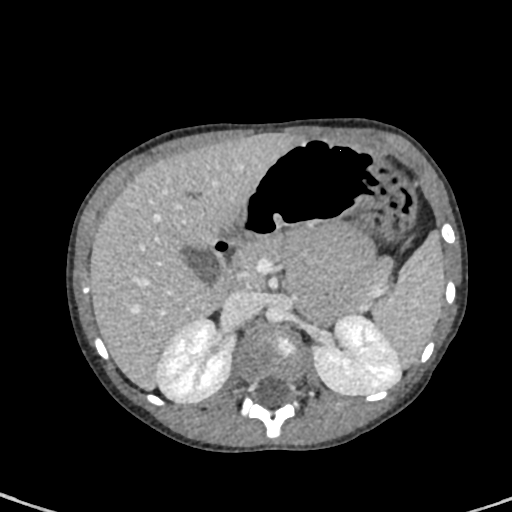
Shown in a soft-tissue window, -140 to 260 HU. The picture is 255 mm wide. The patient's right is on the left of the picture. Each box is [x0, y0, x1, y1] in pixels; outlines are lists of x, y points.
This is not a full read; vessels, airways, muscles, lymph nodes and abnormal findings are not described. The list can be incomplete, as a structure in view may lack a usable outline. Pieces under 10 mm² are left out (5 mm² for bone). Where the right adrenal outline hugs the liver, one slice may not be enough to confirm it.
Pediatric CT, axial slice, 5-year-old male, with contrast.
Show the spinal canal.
Outline 265,377 278,378 286,383 289,393 287,398 282,403 277,405 267,405 257,399 255,395 256,387 260,381.
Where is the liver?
Outline 256,134 304,137 281,150 264,166 247,190 236,217 218,232 209,245 194,247 183,242 177,247 177,255 194,277 209,287 210,313 191,318 170,333 153,365 153,386 145,389 131,380 116,363 94,313 91,260 102,221 121,192 149,167 192,150.
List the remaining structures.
Right kidney: outline 200,319 213,322 216,331 235,334 237,339 231,352 230,372 223,385 211,395 193,403 180,403 168,398 161,391 156,382 156,367 173,334 188,322
Gallbladder: outline 185,244 187,244 193,249 208,248 213,252 220,268 219,276 214,284 208,284 198,278 180,256 179,248
Duodenum: outline 217,240 225,242 230,249 231,275 229,278 227,293 223,304 219,308 213,309 211,305 211,298 222,273 220,262 213,248 213,245
Stomach: outline 312,137 370,150 375,155 379,175 375,197 338,220 288,227 244,241 233,252 219,234 240,215 251,188 267,166 288,148
Pancreas: outline 276,234 281,234 282,236 282,246 279,258 273,262 265,257 260,257 255,262 255,271 262,275 264,279 263,289 259,292 231,291 233,257 238,249 248,242 267,238; outline 383,256 388,256 392,259 392,266 386,285 382,288 373,290 369,298 363,304 355,305 352,302 352,293 357,279
Small intestine: outline 342,222 357,228 372,240 377,258 355,278 350,293 351,308 329,325 316,325 303,317 296,305 298,297 286,286 284,233
Left kidney: outline 347,314 357,314 368,319 381,331 395,351 402,374 399,381 388,389 368,395 342,394 332,390 316,371 313,356 319,346 342,349 334,335 334,327 336,321
Large intestine: outline 382,157 387,158 407,175 413,184 417,198 417,213 413,228 407,236 394,244 384,243 344,219 371,204 377,198 382,183 379,167
Spleen: outline 433,231 439,235 443,262 441,308 437,322 417,357 404,368 394,346 376,324 373,309 376,301 394,286 403,265
Bones: [84, 287, 89, 292]; [95, 339, 107, 358]; [147, 395, 163, 405]; outline 247,398 254,404 257,404 268,411 270,413 269,417 271,420 275,418 275,412 286,404 290,404 293,406 294,414 283,421 279,428 279,434 277,436 269,437 266,432 267,428 265,424 259,418 250,417 247,414 244,415 242,413 244,401; [366, 391, 386, 400]; [421, 343, 433, 361]; [441, 224, 454, 242]; [446, 282, 455, 302]
Skin surface: outline 317,118 365,118 389,124 416,140 437,164 455,197 467,247 467,299 459,327 420,393 402,410 349,441 319,449 243,452 210,451 176,441 150,427 116,401 100,382 80,348 66,291 68,244 76,214 91,187 111,164 134,147 165,132 213,123 270,123